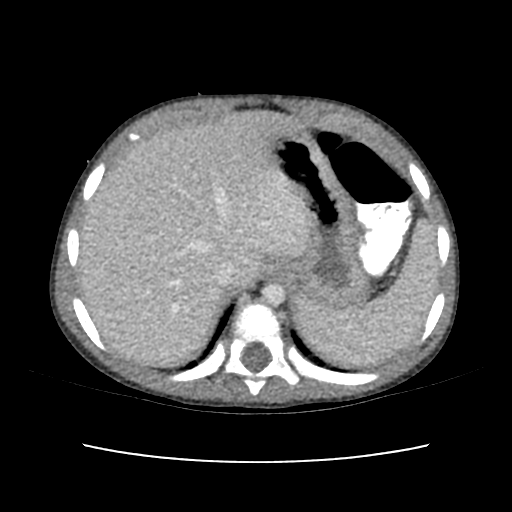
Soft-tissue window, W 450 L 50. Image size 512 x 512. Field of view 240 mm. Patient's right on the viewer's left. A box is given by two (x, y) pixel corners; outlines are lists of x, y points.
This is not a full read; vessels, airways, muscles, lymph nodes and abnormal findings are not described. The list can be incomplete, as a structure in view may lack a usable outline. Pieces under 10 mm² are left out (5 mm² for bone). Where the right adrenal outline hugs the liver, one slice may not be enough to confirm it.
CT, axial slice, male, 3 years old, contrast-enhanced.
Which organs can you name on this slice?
Spinal canal, right lung, esophagus, liver, spleen, stomach and large intestine.
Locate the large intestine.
Outline (311, 123) (344, 126) (373, 142) (394, 161) (417, 194) (418, 206) (403, 247) (381, 281) (370, 278) (360, 260) (354, 209) (308, 136) (307, 126); about 19.4 cm² on this slice.
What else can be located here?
Spinal canal: outline (251, 341) (259, 341) (264, 343) (271, 352) (270, 362) (266, 367) (259, 371) (251, 371) (247, 369) (240, 359) (240, 353) (243, 346)
Right lung: (218, 314)-(227, 330)
Esophagus: outline (269, 257) (279, 258) (284, 264) (285, 273) (283, 277) (278, 281) (270, 281) (264, 278) (260, 272) (262, 263); about 1.1 cm² on this slice
Liver: outline (246, 109) (283, 112) (297, 118) (305, 128) (300, 133) (289, 132) (279, 137) (271, 149) (271, 158) (305, 205) (310, 222) (307, 247) (295, 259) (265, 256) (250, 286) (225, 292) (214, 312) (204, 343) (190, 362) (168, 368) (128, 361) (104, 343) (82, 295) (79, 259) (91, 200) (109, 165) (146, 137) (171, 126) (209, 122) (228, 112); about 89.4 cm² on this slice
Spleen: outline (419, 217) (427, 218) (433, 231) (438, 275) (433, 299) (418, 336) (396, 355) (372, 365) (352, 367) (328, 360) (297, 329) (290, 311) (291, 296) (302, 292) (339, 308) (360, 306) (380, 297) (394, 284) (401, 271); about 21.8 cm² on this slice
Stomach: outline (289, 135) (301, 136) (308, 141) (351, 213) (355, 255) (369, 284) (368, 295) (352, 305) (324, 301) (306, 290) (298, 280) (298, 269) (312, 248) (313, 230) (306, 203) (274, 161) (276, 144); about 17.4 cm² on this slice
Skeleton: (67, 230)-(78, 265); outline (74, 299) (80, 300) (84, 305) (98, 333) (99, 340) (104, 348) (101, 348) (96, 345) (82, 327) (75, 314) (75, 310) (73, 307); (83, 164)-(104, 199); (130, 134)-(138, 139); outline (220, 343) (223, 346) (224, 358) (215, 371) (192, 380) (172, 379) (174, 376) (190, 370) (204, 362) (214, 352) (218, 344); outline (256, 304) (268, 308) (278, 323) (278, 335) (283, 344) (283, 358) (298, 378) (294, 384) (290, 384) (281, 376) (275, 374) (263, 377) (256, 375) (272, 360) (269, 348) (257, 339) (245, 343) (239, 358) (243, 366) (252, 375) (248, 376) (226, 371) (226, 365) (231, 355) (230, 347) (235, 339) (241, 337) (236, 332) (238, 328) (236, 323) (239, 320) (239, 316) (248, 305); (245, 379)-(264, 394); outline (292, 347) (306, 361) (315, 366) (333, 372) (350, 374) (374, 374) (376, 377) (362, 384) (346, 385) (326, 382) (303, 375) (299, 372) (288, 356) (288, 352); (409, 164)-(429, 198); outline (439, 294) (442, 294) (444, 298) (444, 305) (442, 311) (431, 332) (425, 338) (422, 339) (425, 331) (427, 317) (434, 300); (437, 227)-(449, 264)
Outer skin contour: outline (200, 94) (287, 94) (343, 102) (382, 120) (413, 148) (445, 200) (455, 230) (459, 261) (453, 322) (443, 345) (424, 368) (390, 389) (348, 401) (275, 409) (210, 407) (181, 403) (127, 387) (98, 370) (75, 349) (56, 320) (49, 291) (54, 247) (70, 196) (90, 159) (122, 123) (161, 102)